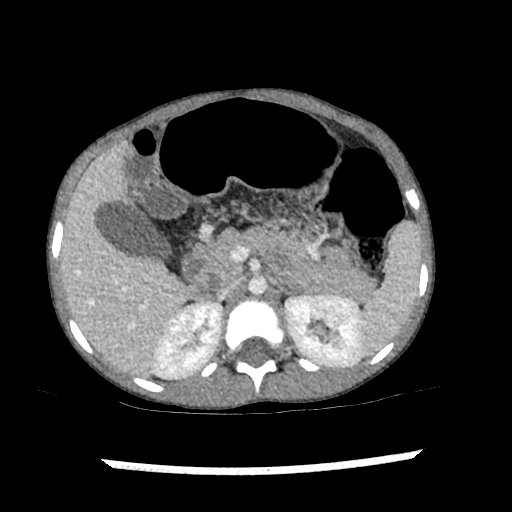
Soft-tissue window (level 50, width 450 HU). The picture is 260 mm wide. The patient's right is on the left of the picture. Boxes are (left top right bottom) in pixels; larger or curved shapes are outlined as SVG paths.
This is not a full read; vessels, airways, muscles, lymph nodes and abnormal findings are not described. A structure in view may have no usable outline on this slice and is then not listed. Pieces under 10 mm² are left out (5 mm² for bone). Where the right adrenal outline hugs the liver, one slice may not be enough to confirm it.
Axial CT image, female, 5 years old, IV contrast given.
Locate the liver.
Outline M124 140L127 142L125 197L100 201L91 213L92 225L115 251L129 258L161 262L176 279L201 298L186 299L164 323L153 343L146 377L118 370L97 351L72 314L61 273L65 215L76 186L99 155Z.
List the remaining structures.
- Spinal canal: outline M253 336H258L262 338L271 350L269 357L263 363L257 366L249 364L244 359L241 353L242 345Z
- Gallbladder: outline M109 200L126 202L148 217L168 241L172 250L170 259L167 261L157 256H131L110 244L98 231L93 219L94 210L97 206Z
- Spleen: outline M406 221L415 222L420 235L421 257L415 298L397 333L384 346L365 357L363 311L386 277L390 236L396 227Z
- Stomach: outline M236 96L261 98L297 108L320 120L332 132L339 144L338 158L317 190L305 193L257 190L232 178L223 192L197 199L162 176L157 153L166 123L200 105Z
- Pancreas: outline M255 226L261 228L265 232V236L252 243L238 245L229 251L231 261L242 264V274L238 279L224 286L226 274L222 266L205 255L194 253L193 249L195 245L198 243L218 242L220 235L230 227L240 233H244Z; outline M296 260L310 262L326 269L342 271L360 270L376 281L375 289L369 298L362 303L342 294L315 292L291 271L290 266Z
- Duodenum: outline M187 255H194L205 258L221 269L223 273V281L213 297L209 298L197 294L186 283L182 267L184 258Z
- Small intestine: outline M147 126L152 129L157 138L155 166L158 175L188 199L186 211L173 219L162 220L150 216L128 196L130 139L136 131Z; outline M270 232L280 233L294 238L309 253V259H294L288 266L289 272L309 290L308 293L296 292L286 294L276 286L264 271L260 257L254 253L251 248L254 244L264 240Z; outline M325 246H340L344 248L355 260V265L349 269L327 267L322 265L317 250L318 248Z
- Large intestine: outline M345 145H365L378 152L391 168L406 205L405 217L385 237L383 269L378 274L369 272L360 264L354 241L338 217H321L311 208L314 195L332 176Z
- Right kidney: outline M200 301L216 302L221 306V336L215 353L205 367L193 375L178 379L155 376L150 370V361L162 330L174 315Z
- Left kidney: outline M295 295H334L348 298L357 305L362 321V349L355 364L328 367L299 353L288 332L284 315L286 299Z
- Bones: (51 222 62 257); (70 320 91 352); (134 378 162 392); (202 363 216 376); outline M252 300L264 302L273 310L277 318V326L283 333L281 341L272 344L264 337L253 335L244 339L235 348L231 349L225 338L230 313L240 303Z; outline M269 360H272L274 362L276 368L274 371H267L262 376L259 387L256 391V387L252 378L245 372H239L237 370V365L239 362H244L254 368H258Z; (299 359 318 371); (370 343 393 363); (405 189 419 209); (419 264 428 295)
- Skin surface: outline M250 89L287 90L312 96L371 122L393 141L416 178L429 213L435 257L429 305L414 338L396 360L367 382L332 399L311 403H260L224 410L186 409L140 399L96 372L72 346L58 321L46 266V239L56 193L77 156L113 128L183 98Z